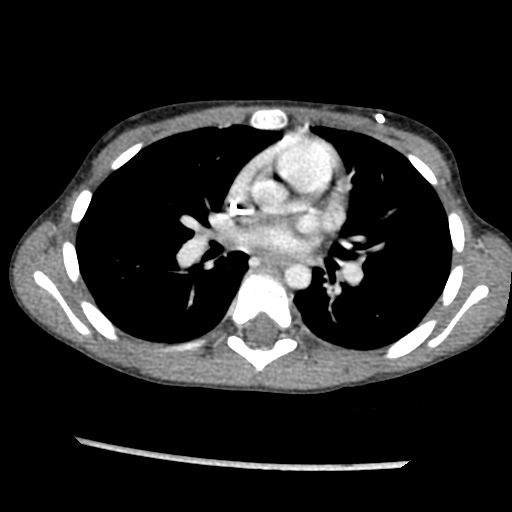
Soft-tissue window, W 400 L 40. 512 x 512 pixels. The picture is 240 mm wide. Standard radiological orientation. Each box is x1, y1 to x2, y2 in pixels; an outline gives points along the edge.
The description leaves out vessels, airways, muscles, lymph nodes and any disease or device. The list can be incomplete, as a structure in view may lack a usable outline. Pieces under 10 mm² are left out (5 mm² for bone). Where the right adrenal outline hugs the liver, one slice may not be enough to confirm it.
Pediatric CT, axial slice, male aged 5.
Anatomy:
- Right lung: outline [234, 123, 272, 130, 275, 139, 241, 170, 229, 189, 223, 209, 209, 218, 210, 226, 187, 243, 184, 253, 188, 258, 199, 255, 212, 238, 244, 252, 248, 256, 247, 271, 222, 320, 209, 332, 189, 341, 171, 344, 135, 339, 118, 329, 87, 292, 76, 254, 76, 228, 98, 183, 147, 144, 183, 130]
- Heart: outline [300, 131, 326, 141, 345, 166, 349, 196, 343, 221, 332, 241, 317, 253, 278, 254, 249, 249, 239, 243, 230, 227, 227, 214, 230, 188, 248, 163, 284, 135]
- Spinal canal: outline [260, 315, 264, 315, 271, 318, 276, 325, 276, 335, 274, 339, 265, 344, 255, 344, 251, 342, 246, 335, 246, 327, 248, 323, 252, 319]
- Esophagus: x1=267 y1=257 x2=283 y2=269
- Left lung: outline [317, 127, 363, 134, 400, 153, 432, 187, 447, 218, 451, 259, 440, 294, 411, 330, 379, 347, 345, 347, 318, 336, 304, 322, 294, 302, 296, 294, 310, 285, 315, 268, 323, 271, 323, 286, 332, 298, 341, 293, 344, 284, 358, 285, 364, 277, 362, 265, 367, 256, 364, 249, 356, 249, 353, 258, 336, 258, 334, 270, 326, 267, 325, 260, 333, 245, 350, 250, 362, 238, 342, 233, 354, 172, 347, 170, 335, 147, 314, 131]
- Bones: outline [37, 271, 40, 271, 51, 281, 71, 312, 87, 328, 89, 332, 88, 333, 83, 334, 77, 330, 57, 299, 50, 292, 36, 282, 34, 278, 34, 273]; x1=63 y1=242 x2=78 y2=280; x1=71 y1=191 x2=91 y2=221; outline [83, 302, 91, 304, 107, 319, 113, 328, 115, 336, 114, 339, 106, 337, 94, 327, 83, 311]; x1=112 y1=144 x2=141 y2=168; outline [231, 336, 239, 338, 251, 350, 271, 350, 276, 342, 285, 338, 293, 340, 296, 343, 296, 345, 292, 350, 273, 359, 260, 370, 258, 370, 253, 364, 229, 346, 228, 339]; outline [252, 274, 267, 276, 278, 282, 285, 290, 288, 298, 289, 325, 282, 327, 264, 311, 259, 311, 252, 318, 241, 324, 234, 320, 233, 311, 237, 303, 238, 294, 245, 280]; outline [261, 110, 279, 110, 285, 115, 286, 121, 280, 127, 257, 127, 253, 125, 252, 118, 256, 112]; outline [432, 320, 435, 322, 434, 326, 430, 333, 422, 342, 406, 354, 397, 357, 388, 357, 389, 350, 393, 345, 421, 325]; x1=409 y1=155 x2=436 y2=183; outline [479, 285, 484, 285, 487, 287, 487, 294, 475, 303, 473, 303, 460, 316, 449, 333, 437, 345, 433, 347, 430, 346, 428, 343, 437, 337, 448, 326, 471, 293]; outline [458, 266, 462, 268, 461, 283, 454, 298, 448, 304, 445, 305, 443, 300, 444, 289, 450, 274]; x1=449 y1=213 x2=464 y2=251
- Skin surface: outline [204, 100, 298, 100, 369, 107, 401, 114, 431, 129, 450, 149, 473, 208, 489, 223, 510, 235, 510, 303, 497, 326, 469, 349, 417, 371, 311, 395, 224, 391, 152, 383, 103, 365, 39, 327, 20, 307, 10, 285, 10, 262, 25, 231, 59, 195, 92, 147, 112, 127, 152, 108]